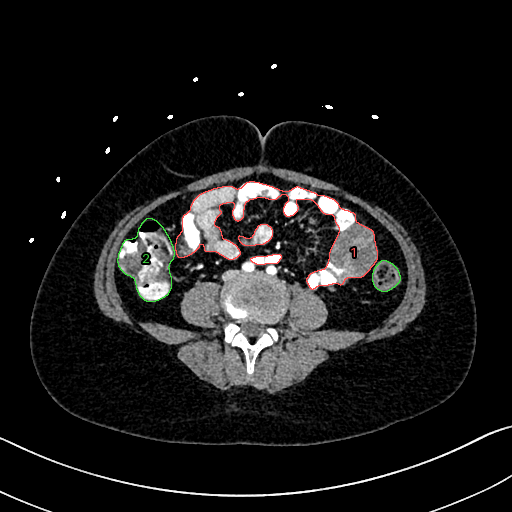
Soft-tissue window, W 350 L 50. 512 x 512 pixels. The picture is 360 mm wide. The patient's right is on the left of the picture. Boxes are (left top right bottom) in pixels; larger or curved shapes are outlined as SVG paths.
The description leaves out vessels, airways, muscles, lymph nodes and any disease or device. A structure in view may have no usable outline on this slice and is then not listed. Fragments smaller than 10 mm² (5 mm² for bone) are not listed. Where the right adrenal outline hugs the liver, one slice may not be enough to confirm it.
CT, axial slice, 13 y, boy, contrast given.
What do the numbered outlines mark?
1: small bowel
2: large bowel
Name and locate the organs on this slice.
Large bowel: outline M146 218L156 220L163 227L174 250L173 259L168 267L171 288L167 295L155 301H146L139 295L134 279L125 274L117 262L122 243L137 235L138 228Z; (372 260 400 291). Small bowel at outline M249 181L283 191L298 186L334 199L341 208L353 212L357 222L373 231L376 261L361 277H348L340 285L333 283L311 289L306 278L326 266L339 228L334 217L323 213L310 199H297V211L286 216L283 207L288 197L285 194L276 199H250L238 221L232 215V202L219 206L221 213L214 224L224 239L237 246L240 251L237 257L228 259L215 251H205L202 244L191 254L178 257L176 238L182 230V217L193 200L213 188L232 186L237 189Z; (238 224 272 245); (250 254 281 264). The bone is at outline M230 324H234L239 328L237 332L243 335L250 345H254L264 334L268 332L269 328L275 330L277 334V338L275 340L273 338L272 343L270 345L263 347L258 352L255 357L253 370L251 373H249L247 369L246 355L244 351L239 346L232 345L230 342L226 341L225 329Z; (226 299 246 318). The body surface (skin) is at outline M210 116L242 118L263 130L290 121L335 128L377 151L427 200L461 256L471 285L477 322L475 348L467 374L456 391L438 407L377 433L329 445H202L138 439L96 427L65 410L48 393L32 360L30 322L40 284L60 242L87 204L134 155L169 130Z.